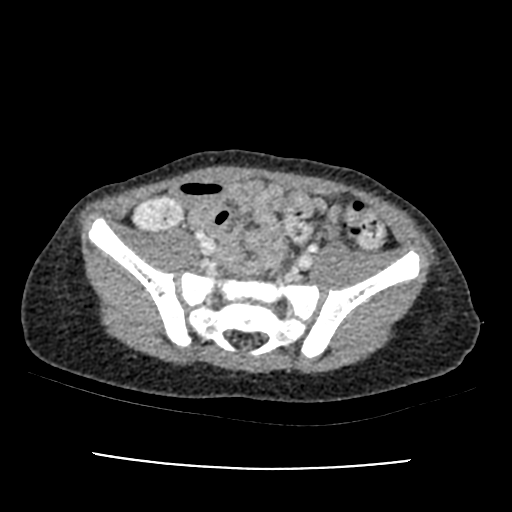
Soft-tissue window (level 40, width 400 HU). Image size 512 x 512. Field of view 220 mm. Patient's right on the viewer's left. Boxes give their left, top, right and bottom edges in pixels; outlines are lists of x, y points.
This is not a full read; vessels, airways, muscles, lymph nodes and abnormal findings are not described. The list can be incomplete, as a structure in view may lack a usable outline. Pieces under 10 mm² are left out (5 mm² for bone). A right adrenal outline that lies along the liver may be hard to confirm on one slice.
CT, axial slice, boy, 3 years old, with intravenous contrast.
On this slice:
[{"structure": "small intestine", "location": ["outline (249, 178) (277, 184) (283, 190) (298, 188) (322, 197) (328, 204) (340, 205) (338, 225) (341, 234) (326, 240) (321, 231) (323, 217) (320, 214) (309, 219) (306, 205) (290, 207) (280, 214) (289, 251) (277, 267) (257, 275) (223, 269) (213, 255) (216, 237) (208, 231) (191, 227) (184, 205) (170, 195) (168, 189) (187, 180) (234, 182)"]},
{"structure": "large intestine", "location": ["left=131, top=196, right=184, bottom=233", "left=282, top=207, right=314, bottom=247", "left=342, top=198, right=386, bottom=250"]},
{"structure": "bones", "location": ["outline (99, 218) (140, 259) (158, 271) (173, 274) (175, 294) (184, 313) (186, 332) (190, 339) (187, 345) (178, 345) (169, 337) (159, 310) (145, 286) (90, 239) (88, 233) (92, 224)", "left=181, top=272, right=214, bottom=305", "outline (234, 303) (260, 306) (269, 310) (280, 321) (298, 320) (304, 325) (303, 332) (286, 344) (278, 345) (269, 351) (255, 355) (252, 352) (266, 344) (270, 338) (265, 332) (244, 331) (236, 328) (225, 329) (221, 334) (233, 348) (233, 350) (227, 350) (212, 338) (207, 338) (199, 333) (189, 320) (190, 314) (194, 310) (203, 307) (218, 312)", "outline (229, 280) (237, 282) (262, 282) (274, 285) (276, 288) (279, 288) (281, 285) (284, 287) (289, 285) (315, 286) (318, 290) (319, 296) (311, 315) (306, 319) (302, 319) (294, 313) (292, 304) (284, 294) (269, 302) (251, 296) (228, 299) (222, 288)", "outline (410, 251) (417, 254) (419, 258) (419, 270) (415, 277) (395, 283) (372, 294) (345, 316) (320, 353) (312, 357) (303, 353) (304, 341) (316, 322) (330, 290) (341, 290) (362, 282) (384, 270)"]},
{"structure": "skin surface", "location": ["outline (214, 150) (248, 150) (342, 166) (372, 178) (413, 205) (438, 231) (467, 284) (477, 315) (478, 331) (465, 357) (449, 371) (419, 383) (374, 395) (319, 403) (244, 398) (178, 399) (147, 395) (78, 377) (40, 359) (24, 336) (22, 296) (36, 259) (66, 215) (80, 200) (99, 188) (185, 156)"]}]